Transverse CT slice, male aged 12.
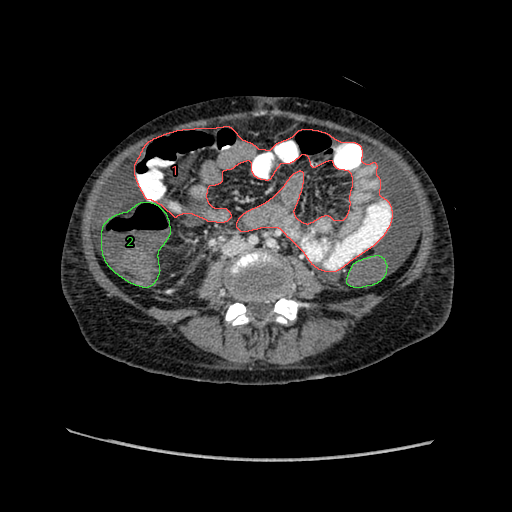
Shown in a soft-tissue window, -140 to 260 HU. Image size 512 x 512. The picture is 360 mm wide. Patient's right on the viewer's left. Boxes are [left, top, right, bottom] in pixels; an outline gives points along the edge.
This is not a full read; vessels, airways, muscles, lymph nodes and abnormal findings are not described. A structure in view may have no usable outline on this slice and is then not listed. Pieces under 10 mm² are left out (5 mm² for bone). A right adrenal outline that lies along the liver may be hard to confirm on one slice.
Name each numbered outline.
1: small intestine
2: large intestine
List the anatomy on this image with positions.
Large intestine at outline 140,202 158,205 166,213 170,226 170,234 157,255 159,274 155,282 148,287 130,283 115,273 105,262 101,250 103,224 112,216 126,212; [346, 255, 387, 287]. Small intestine at outline 223,126 231,127 243,140 266,150 301,129 318,130 341,142 359,144 361,160 366,164 376,163 379,194 391,206 392,218 386,232 373,246 340,269 324,271 311,264 277,227 240,231 236,227 238,218 271,198 299,170 303,172 303,183 293,211 299,220 307,224 324,215 334,220 342,220 346,216 350,204 351,174 336,168 331,160 312,167 304,154 290,163 281,163 268,180 254,176 248,160 224,170 222,181 210,185 206,194 213,207 226,208 230,212 231,217 224,222 207,221 191,213 174,217 160,204 144,197 134,175 134,164 148,141 176,130. The skeleton is at [226, 303, 248, 325]; [238, 254, 257, 265]; [273, 299, 298, 323]. Outer skin contour at outline 227,96 292,96 332,104 375,123 413,155 437,191 451,237 453,293 449,314 438,330 350,373 271,385 214,383 153,373 107,357 90,346 65,298 60,277 66,231 84,184 103,158 145,123 182,106.